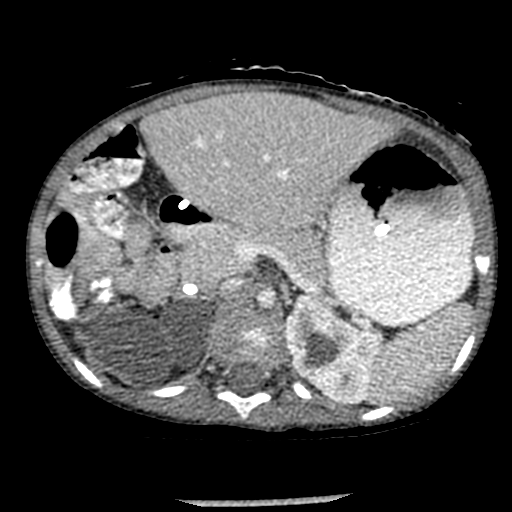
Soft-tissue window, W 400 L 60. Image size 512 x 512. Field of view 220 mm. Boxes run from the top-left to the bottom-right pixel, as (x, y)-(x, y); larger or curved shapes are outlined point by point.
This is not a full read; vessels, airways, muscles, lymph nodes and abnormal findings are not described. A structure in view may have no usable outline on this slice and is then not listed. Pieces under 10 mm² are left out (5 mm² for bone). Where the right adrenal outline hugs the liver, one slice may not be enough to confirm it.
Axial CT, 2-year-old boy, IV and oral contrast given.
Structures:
- Vertebral canal: (225, 360)-(266, 396)
- Liver: outline (238, 92) (297, 94) (350, 114) (386, 121) (396, 126) (397, 132) (343, 176) (311, 224) (274, 231) (248, 227) (216, 215) (174, 185) (152, 155) (139, 126) (152, 112) (192, 100)
- Spleen: outline (465, 300) (473, 306) (473, 324) (446, 372) (405, 400) (386, 405) (371, 403) (369, 392) (372, 373) (382, 346) (405, 329) (426, 322)
- Stomach: outline (397, 142) (415, 144) (428, 150) (460, 179) (471, 204) (475, 243) (471, 282) (459, 299) (411, 324) (390, 327) (354, 313) (332, 299) (326, 283) (327, 224) (324, 213) (340, 183) (356, 166) (378, 149)
- Pancreas: outline (228, 226) (274, 234) (310, 228) (316, 234) (322, 248) (323, 287) (301, 272) (282, 249) (261, 240) (245, 240) (235, 244) (225, 256) (220, 278) (214, 282) (205, 283) (182, 278) (180, 257) (186, 242) (208, 229)
- Duodenum: outline (171, 192) (184, 195) (199, 208) (215, 216) (220, 224) (208, 227) (185, 241) (177, 242) (173, 240) (158, 222) (155, 215) (156, 207) (160, 199); (177, 281)-(208, 295)
- Small bowel: outline (62, 184) (76, 197) (94, 194) (83, 211) (83, 218) (106, 239) (122, 245) (126, 241) (131, 217) (139, 216) (159, 226) (173, 243) (182, 244) (177, 260) (175, 295) (155, 307) (122, 295) (93, 319) (81, 350) (71, 337) (72, 329) (80, 320) (72, 289) (85, 233) (78, 213) (54, 201)
- Large bowel: outline (53, 205) (64, 206) (75, 213) (82, 229) (81, 248) (70, 288) (71, 297) (77, 308) (77, 320) (74, 322) (59, 319) (53, 313) (47, 300) (43, 269) (43, 228); outline (125, 123) (132, 123) (137, 128) (147, 158) (137, 183) (125, 189) (129, 200) (128, 219) (124, 240) (118, 242) (101, 234) (86, 218) (87, 208) (97, 193) (72, 193) (66, 184) (66, 176) (71, 167) (91, 148)
- Right kidney: outline (181, 297) (204, 297) (212, 303) (203, 349) (189, 369) (170, 375) (158, 384) (140, 387) (118, 381) (84, 357) (91, 326) (108, 310) (116, 307) (155, 309)
- Left kidney: outline (300, 293) (323, 303) (358, 329) (382, 337) (365, 400) (348, 403) (333, 399) (294, 368) (286, 339) (287, 320)
- Bone: outline (75, 360) (83, 364) (95, 376) (101, 385) (98, 386) (88, 380) (76, 367) (74, 362); (154, 386)-(184, 396); outline (226, 391) (229, 391) (240, 398) (248, 398) (257, 393) (265, 393) (270, 397) (267, 401) (263, 401) (253, 407) (247, 413) (246, 416) (243, 417) (233, 405) (228, 401) (218, 397) (218, 394); (243, 328)-(265, 342); (294, 383)-(310, 398); (362, 407)-(392, 419); (452, 336)-(474, 371); (475, 256)-(489, 273)
- Body surface (skin): outline (246, 75) (274, 76) (364, 90) (404, 102) (454, 129) (477, 158) (490, 189) (497, 227) (498, 271) (493, 310) (480, 347) (465, 372) (448, 392) (423, 411) (382, 425) (333, 431) (268, 432) (221, 425) (170, 423) (127, 411) (94, 395) (62, 369) (46, 346) (30, 306) (26, 246) (34, 202) (55, 162) (81, 135) (143, 96) (189, 82)